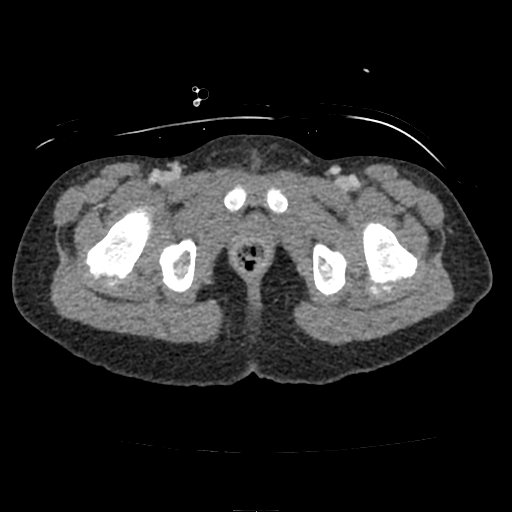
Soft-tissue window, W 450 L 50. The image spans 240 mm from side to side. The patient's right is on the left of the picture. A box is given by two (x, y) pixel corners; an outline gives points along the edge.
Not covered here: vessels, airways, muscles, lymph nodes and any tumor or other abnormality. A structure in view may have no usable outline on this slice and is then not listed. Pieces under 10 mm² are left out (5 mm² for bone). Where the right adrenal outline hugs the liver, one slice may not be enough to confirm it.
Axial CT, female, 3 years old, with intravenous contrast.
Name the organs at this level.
Rectum, right proximal femur and left proximal femur.
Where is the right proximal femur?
Outline (135, 208) (144, 209) (149, 213) (150, 224) (145, 243) (131, 270) (121, 278) (106, 273) (102, 273) (96, 278) (90, 270) (91, 267) (86, 262) (88, 253) (117, 222).
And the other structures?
- Rectum: (230, 237)-(269, 277)
- Left proximal femur: (364, 224)-(416, 282)
- Other bones: (160, 240)-(195, 291); (224, 188)-(245, 209); (268, 190)-(287, 211); (314, 245)-(345, 294)
- Skin surface: outline (237, 133) (281, 136) (326, 157) (381, 156) (408, 161) (431, 171) (452, 192) (485, 251) (491, 272) (486, 293) (460, 322) (411, 355) (385, 367) (325, 384) (282, 383) (261, 378) (215, 386) (172, 386) (142, 381) (113, 373) (77, 357) (45, 336) (24, 317) (12, 288) (18, 245) (37, 204) (61, 175) (99, 158) (130, 154) (176, 155) (212, 139)